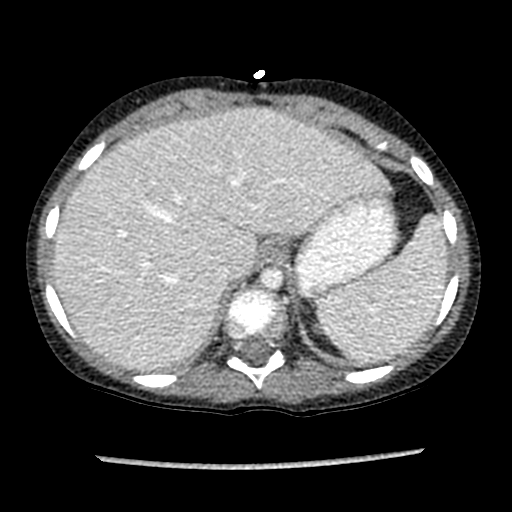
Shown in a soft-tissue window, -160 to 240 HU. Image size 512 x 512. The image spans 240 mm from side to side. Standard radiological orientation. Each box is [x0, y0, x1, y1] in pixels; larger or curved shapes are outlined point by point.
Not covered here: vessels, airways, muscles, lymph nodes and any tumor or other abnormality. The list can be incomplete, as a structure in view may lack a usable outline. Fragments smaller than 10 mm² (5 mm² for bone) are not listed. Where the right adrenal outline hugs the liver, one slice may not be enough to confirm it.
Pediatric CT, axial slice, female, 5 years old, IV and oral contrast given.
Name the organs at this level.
Liver, spinal canal, esophagus, stomach and spleen.
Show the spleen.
Outline 425,214 438,216 445,244 443,288 431,322 409,347 387,359 372,363 347,360 321,326 314,311 316,298 320,292 336,288 395,260 406,247 414,226; 24.5 cm².
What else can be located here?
Liver: outline 250,107 277,112 331,136 380,168 390,181 389,190 330,212 298,237 263,234 255,246 251,266 221,291 203,343 179,364 148,370 106,357 93,348 72,324 60,305 55,285 58,224 82,178 104,154 135,136 176,122; 111.8 cm²
Spinal canal: [241, 338, 268, 363]
Esophagus: [256, 238, 290, 263]; 1.5 cm²
Stomach: outline 378,196 387,198 396,213 397,236 391,253 373,268 346,282 314,293 302,291 295,278 294,260 306,234 332,213; 14.9 cm²
Bones: [45, 207, 59, 236]; outline 48,286 51,287 55,292 59,305 65,315 73,335 65,329 52,311 46,296 46,289; [79, 142, 104, 169]; [135, 374, 175, 387]; outline 277,351 281,353 283,363 275,369 273,369 263,378 260,387 258,387 247,374 231,367 228,364 228,361 235,357 250,368 263,368 266,366 269,359; [229, 291, 278, 333]; outline 384,366 389,366 391,368 386,374 372,381 355,383 347,379 348,375 353,372 362,372 365,370; [411, 157, 432, 183]; [436, 276, 457, 323]; [442, 211, 456, 242]
Skin surface: outline 195,75 237,79 314,78 340,82 388,103 427,141 452,176 469,208 481,265 479,296 471,327 457,352 435,374 397,397 355,409 295,414 251,409 208,413 161,408 122,397 81,379 58,359 36,318 26,273 28,227 40,192 68,147 102,109 147,84